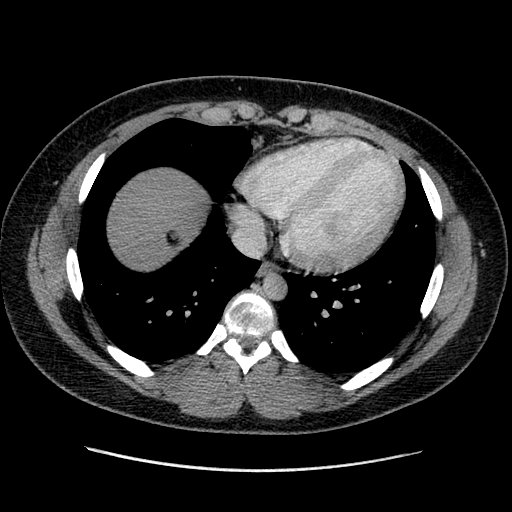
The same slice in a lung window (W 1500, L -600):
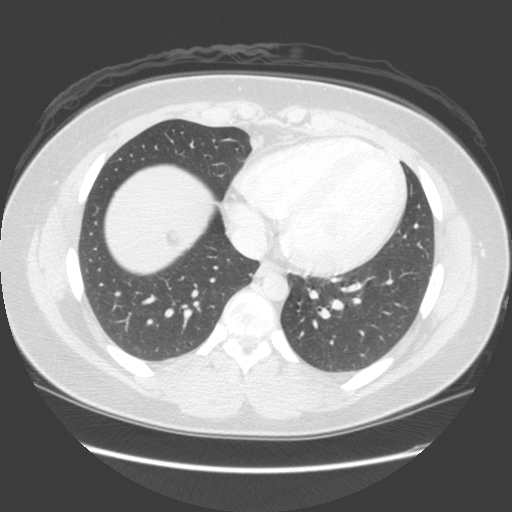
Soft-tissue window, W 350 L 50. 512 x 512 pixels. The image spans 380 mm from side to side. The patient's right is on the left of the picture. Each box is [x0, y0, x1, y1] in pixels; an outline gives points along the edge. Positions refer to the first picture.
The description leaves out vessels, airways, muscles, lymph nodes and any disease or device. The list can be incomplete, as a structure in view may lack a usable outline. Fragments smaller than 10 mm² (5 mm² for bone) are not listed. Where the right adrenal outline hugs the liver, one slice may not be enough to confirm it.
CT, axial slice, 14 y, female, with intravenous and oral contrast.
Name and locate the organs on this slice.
The right lung is at outline 174,118 204,126 240,128 249,136 251,151 220,201 200,180 175,165 153,165 136,171 113,193 105,212 103,232 110,253 120,266 130,272 157,272 197,240 215,208 218,208 225,235 239,253 255,262 255,272 250,274 251,281 228,299 215,326 201,344 176,357 149,361 117,345 96,318 84,291 78,241 84,205 106,161 142,131 with a hole 151,295 155,299 145,304 143,301 with a hole 170,308 174,312 168,318 165,311 with a hole 184,309 192,311 185,325 183,324. Liver: outline 159,167 171,167 196,179 210,195 209,212 199,233 158,268 145,271 129,269 108,243 105,231 108,209 115,195 130,179. Heart: outline 326,134 362,138 388,150 402,170 404,198 389,233 364,260 344,271 307,275 283,269 267,256 231,186 246,163 262,150. Spinal canal at [240, 335, 257, 349]. Esophagus at [256, 262, 279, 276]. Left lung at outline 404,164 419,180 433,216 433,266 417,315 404,335 366,367 355,371 323,371 313,367 293,350 280,324 280,312 290,289 286,276 315,276 338,282 339,275 372,258 394,233 404,211 with a hole 356,282 362,285 358,290 341,290 with a hole 312,289 318,293 316,298 309,296 with a hole 334,299 344,305 340,310 331,306 with a hole 323,307 330,313 328,318 319,314. The bones are at [66, 250, 82, 298]; outline 102,154 103,161 101,166 87,194 80,201 79,193 83,179 92,164; outline 110,346 141,361 152,374 149,376 139,376 131,372 112,356 108,350 108,347; outline 218,325 224,327 226,336 216,343 206,354 199,354 198,351 208,341; outline 232,338 241,348 240,354 243,356 249,357 252,355 263,341 268,344 270,351 267,355 260,358 250,366 244,373 241,366 235,358 230,355 224,348 224,344; [225, 315, 229, 321]; [229, 324, 241, 332]; outline 244,294 253,294 263,299 269,306 270,314 267,314 268,313 266,310 253,302 241,301 235,304 234,302; [250, 330, 256, 334]; outline 275,331 279,331 282,334 288,348 296,358 296,361 293,362 286,359 274,345 271,336; outline 386,359 391,360 390,364 379,375 367,383 353,389 345,389 342,387 360,372; outline 420,169 422,169 431,180 439,196 442,211 441,217 439,218 433,212 426,192 424,190 422,184 422,177 419,171; outline 439,265 441,266 443,272 441,286 433,306 425,316 421,309 422,302 426,295 434,270. Skin surface at outline 219,74 319,82 382,98 435,124 477,167 501,212 510,245 510,273 486,341 469,365 446,386 421,401 381,417 330,431 300,435 208,433 155,425 86,403 54,384 26,356 12,331 1,293 0,239 1,218 29,165 64,127 107,98 159,80.